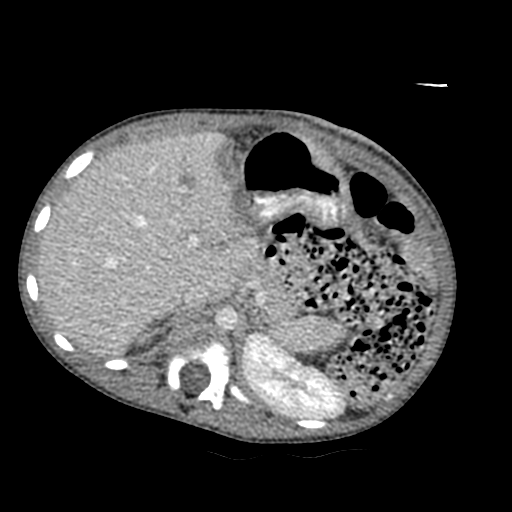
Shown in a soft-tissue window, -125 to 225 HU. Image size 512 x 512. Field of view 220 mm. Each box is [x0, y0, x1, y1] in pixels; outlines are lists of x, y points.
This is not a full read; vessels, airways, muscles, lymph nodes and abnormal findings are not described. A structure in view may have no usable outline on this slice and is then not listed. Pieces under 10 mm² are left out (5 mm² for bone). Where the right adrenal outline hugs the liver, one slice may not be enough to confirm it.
Pediatric CT, axial slice, boy under 2 years old, IV and oral contrast given.
On this slice:
- Spinal canal: outline 189,364 199,364 203,366 209,373 208,384 202,390 193,395 185,393 182,388 180,380 180,374 183,368
- Liver: outline 210,133 225,135 215,151 214,161 232,183 231,209 257,237 257,255 250,274 234,287 166,310 132,337 122,356 101,355 81,347 50,317 38,282 40,243 58,202 88,166 112,149 139,142
- Spleen: outline 305,315 324,316 340,323 347,330 346,339 341,344 329,349 316,352 297,352 286,348 270,335 272,328 288,320
- Stomach: outline 277,128 288,128 306,135 343,169 351,202 351,211 343,222 327,227 317,225 309,221 300,209 283,213 262,225 254,219 242,186 242,159 256,139
- Pancreas: outline 258,260 262,260 270,265 278,280 296,304 299,311 298,315 280,320 271,317 266,312 266,299 264,291 254,276 254,270
- Small intestine: outline 356,170 374,176 416,217 433,259 437,293 424,271 408,265 406,258 393,246 369,250 344,227 353,211 349,180
- Large intestine: outline 297,211 315,226 343,227 351,239 369,252 392,249 408,267 423,274 435,296 433,326 427,333 419,358 369,411 350,409 344,395 325,372 332,351 349,338 349,328 334,317 301,312 272,265 261,257 267,227
- Right adrenal gland: [154, 319, 172, 335]
- Right kidney: [134, 331, 155, 348]
- Left kidney: outline 252,333 266,335 302,365 312,367 322,374 342,395 345,402 343,412 326,419 288,417 274,413 251,389 243,372 244,341
- Bones: [26, 275, 37, 300]; [35, 206, 50, 231]; [55, 334, 72, 350]; [66, 152, 92, 177]; [106, 359, 126, 369]; [168, 358, 184, 388]; outline 214,344 218,344 224,349 223,354 227,357 225,365 227,367 228,372 227,381 223,386 220,402 221,404 218,408 214,407 213,403 209,399 199,399 200,394 210,384 211,372 208,365 203,361 200,355 194,357 198,354 204,353; [298, 420, 323, 428]
- Skin surface: outline 179,109 285,110 320,118 356,132 380,146 427,195 441,220 453,258 455,299 452,317 445,342 431,370 413,394 388,417 356,433 321,441 236,439 93,387 60,363 39,339 20,296 19,258 30,215 45,186 75,150 103,130 133,116